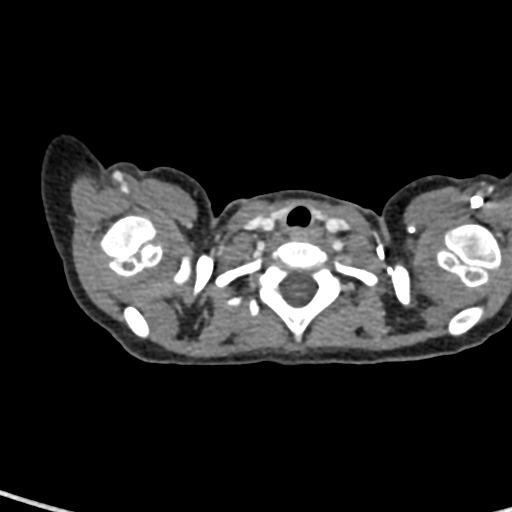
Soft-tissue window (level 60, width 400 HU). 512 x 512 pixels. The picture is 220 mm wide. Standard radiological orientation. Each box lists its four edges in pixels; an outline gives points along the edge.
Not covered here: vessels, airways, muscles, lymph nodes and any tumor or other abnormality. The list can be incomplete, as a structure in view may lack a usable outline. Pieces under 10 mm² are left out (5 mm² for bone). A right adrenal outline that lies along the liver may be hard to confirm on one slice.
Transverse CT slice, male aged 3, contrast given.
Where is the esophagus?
At left=289, top=227, right=324, bottom=240.
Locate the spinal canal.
At left=280, top=273, right=316, bottom=306.
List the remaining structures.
- Bones: left=101, top=216, right=161, bottom=276; left=124, top=307, right=148, bottom=336; left=174, top=258, right=189, bottom=283; left=194, top=256, right=212, bottom=292; left=216, top=259, right=260, bottom=287; left=227, top=298, right=239, bottom=305; left=250, top=300, right=257, bottom=313; outline (271, 266) (275, 266) (286, 273) (277, 284) (275, 290) (293, 308) (302, 308) (313, 299) (319, 288) (313, 275) (320, 270) (328, 270) (339, 283) (337, 296) (308, 322) (299, 335) (260, 297) (262, 287) (260, 277); left=273, top=241, right=326, bottom=267; left=336, top=262, right=377, bottom=285; left=387, top=266, right=409, bottom=304; outline (469, 224) (478, 225) (487, 230) (495, 240) (500, 254) (500, 261) (496, 267) (482, 268) (487, 274) (487, 280) (476, 286) (467, 285) (455, 272) (444, 268) (438, 262) (438, 254) (441, 251) (445, 251) (452, 254) (460, 265) (467, 265) (447, 246) (445, 237) (452, 230); left=449, top=308, right=481, bottom=333; left=470, top=195, right=483, bottom=208
- Skin surface: outline (63, 137) (82, 142) (108, 161) (183, 172) (219, 203) (271, 192) (303, 191) (376, 206) (410, 182) (427, 176) (510, 173) (510, 326) (463, 351) (413, 361) (184, 365) (140, 359) (122, 347) (77, 303) (52, 241) (42, 206) (40, 173) (46, 150)